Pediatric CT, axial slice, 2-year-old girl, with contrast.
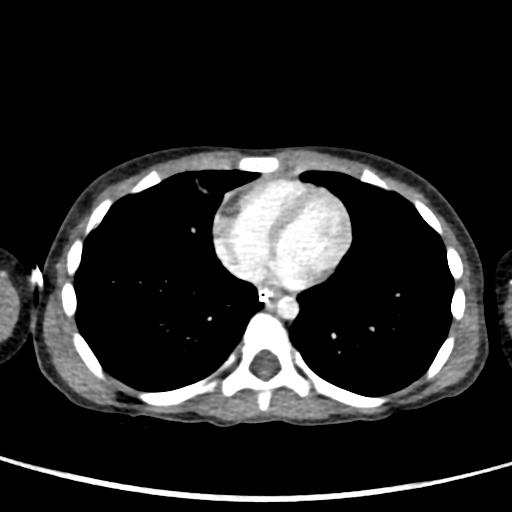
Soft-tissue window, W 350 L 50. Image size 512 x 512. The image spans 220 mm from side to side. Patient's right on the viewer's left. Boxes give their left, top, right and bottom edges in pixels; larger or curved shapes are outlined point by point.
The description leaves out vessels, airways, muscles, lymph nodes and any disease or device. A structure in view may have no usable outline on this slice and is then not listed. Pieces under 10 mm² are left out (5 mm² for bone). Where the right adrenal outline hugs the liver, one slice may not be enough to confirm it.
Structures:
Spinal canal: left=249, top=350, right=278, bottom=379
Right lung: outline (209, 170) (252, 172) (255, 175) (223, 193) (213, 212) (209, 233) (218, 262) (234, 278) (255, 289) (260, 307) (251, 314) (227, 356) (210, 373) (172, 389) (139, 389) (113, 375) (100, 362) (78, 326) (76, 275) (82, 263) (84, 245) (110, 209) (123, 198) (131, 198) (177, 174) with a hole (196, 176) (212, 193) (210, 196) (195, 190) (193, 179)
Heart: outline (266, 179) (287, 179) (319, 187) (336, 197) (347, 215) (351, 240) (334, 269) (324, 279) (300, 290) (239, 277) (222, 263) (216, 252) (213, 225) (224, 196) (242, 186)
Esophagus: left=258, top=288, right=273, bottom=301
Bones: left=62, top=284, right=75, bottom=315; left=67, top=241, right=81, bottom=273; left=74, top=334, right=101, bottom=377; left=87, top=200, right=110, bottom=230; left=133, top=172, right=159, bottom=191; outline (201, 381) (204, 381) (204, 386) (211, 383) (214, 383) (214, 385) (211, 389) (208, 389) (200, 393) (196, 393) (175, 404) (155, 405) (147, 402) (141, 397) (143, 394) (177, 390); outline (258, 314) (269, 315) (280, 324) (290, 348) (289, 354) (293, 368) (308, 385) (305, 395) (300, 395) (287, 385) (271, 388) (265, 409) (260, 408) (258, 401) (263, 389) (243, 387) (226, 395) (222, 388) (223, 382) (239, 367) (243, 359) (242, 349) (245, 345) (245, 334) (251, 320) with a hole (264, 348) (269, 349) (278, 357) (282, 367) (267, 382) (255, 377) (248, 369) (254, 355); left=240, top=158, right=277, bottom=172; outline (296, 353) (300, 356) (303, 363) (322, 380) (348, 392) (367, 398) (380, 399) (382, 401) (378, 405) (372, 407) (359, 407) (345, 403) (318, 391) (312, 379) (296, 362); left=361, top=170, right=386, bottom=187; left=416, top=201, right=441, bottom=232; left=429, top=338, right=453, bottom=377; left=447, top=249, right=462, bottom=277; left=451, top=289, right=464, bottom=318
Skin surface: outline (301, 145) (360, 150) (405, 166) (444, 197) (486, 260) (494, 261) (510, 252) (510, 360) (493, 357) (467, 388) (430, 405) (376, 420) (319, 426) (281, 423) (217, 426) (103, 413) (82, 407) (65, 397) (28, 354) (19, 354) (1, 362) (1, 249) (29, 262) (42, 258) (76, 199) (103, 173) (132, 158) (171, 148)